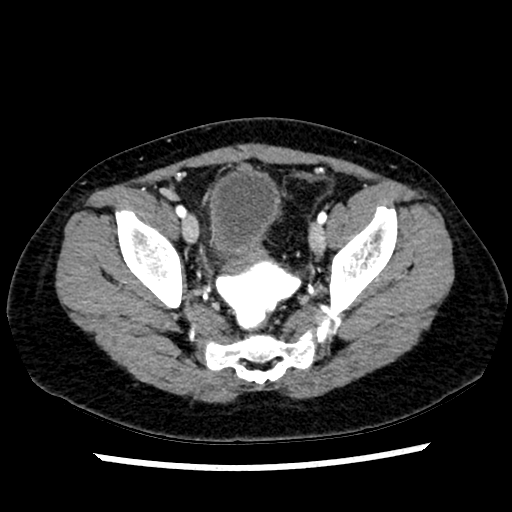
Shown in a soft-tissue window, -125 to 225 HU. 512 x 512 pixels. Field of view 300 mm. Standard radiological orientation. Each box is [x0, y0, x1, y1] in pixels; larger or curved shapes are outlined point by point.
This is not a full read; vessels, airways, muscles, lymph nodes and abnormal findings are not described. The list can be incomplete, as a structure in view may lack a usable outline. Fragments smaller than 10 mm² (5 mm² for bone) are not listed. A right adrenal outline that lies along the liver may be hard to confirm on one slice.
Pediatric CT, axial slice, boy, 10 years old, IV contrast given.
Structures:
| Organ or tissue | Where |
|---|---|
| Bladder | outline 241,168 258,170 273,179 279,190 279,206 263,235 250,249 244,252 227,252 217,249 213,243 211,193 223,176 |
| Rectum | outline 264,252 298,276 302,283 291,296 276,306 268,323 254,331 246,331 237,324 234,311 218,293 215,279 220,274 236,273 248,268 |
| Bone | outline 123,210 133,212 141,222 163,236 176,252 180,262 182,282 181,299 176,307 166,305 131,271 124,260 116,220 116,212; outline 307,332 311,334 313,343 313,355 310,364 305,368 291,365 274,380 267,378 262,383 249,381 240,377 235,368 230,365 214,370 207,365 206,348 211,342 221,346 234,343 239,345 248,340 261,338 294,344 with a hole 275,355 281,355 284,359 277,363 272,370 266,372 250,371 235,362 239,357 246,357 263,363; outline 379,206 393,209 396,215 396,240 391,255 379,273 353,301 329,318 329,330 319,341 317,330 332,312 330,281 333,259 371,222 |
| Body surface (skin) | outline 262,116 314,122 371,140 413,160 443,187 488,250 508,293 495,343 480,376 470,386 431,409 394,425 344,437 287,443 207,445 161,439 93,417 44,391 22,358 8,318 7,300 22,251 57,201 86,171 119,152 194,126 |